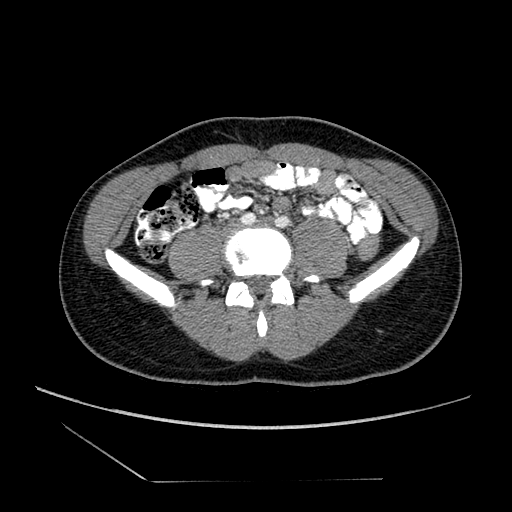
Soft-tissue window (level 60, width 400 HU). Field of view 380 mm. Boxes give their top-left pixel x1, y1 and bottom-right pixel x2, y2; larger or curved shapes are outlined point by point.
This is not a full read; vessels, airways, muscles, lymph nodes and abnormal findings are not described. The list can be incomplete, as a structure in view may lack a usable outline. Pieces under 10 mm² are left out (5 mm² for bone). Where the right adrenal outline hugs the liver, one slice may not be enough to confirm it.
Transverse CT slice, boy, 15 years old, with intravenous and oral contrast.
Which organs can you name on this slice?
Large intestine and small intestine.
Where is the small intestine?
Outline [254, 158, 347, 172, 378, 204, 382, 213, 379, 231, 352, 242, 338, 221, 300, 213, 301, 205, 319, 204, 325, 199, 323, 195, 306, 188, 276, 191, 254, 182, 242, 183, 235, 189, 253, 198, 250, 206, 206, 212, 187, 174].
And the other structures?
Large intestine: outline [180, 175, 184, 177, 198, 201, 201, 220, 197, 226, 179, 232, 171, 240, 167, 255, 161, 263, 150, 264, 141, 258, 136, 248, 133, 235, 135, 218, 148, 195, 158, 185, 170, 182]; x1=356 y1=234 x2=379 y2=261
Bones: outline [108, 250, 112, 251, 145, 274, 164, 284, 173, 297, 173, 304, 164, 305, 160, 303, 130, 281, 120, 276, 112, 268, 106, 258, 106, 252]; x1=202 y1=280 x2=210 y2=285; outline [245, 230, 270, 230, 279, 234, 288, 243, 290, 258, 281, 275, 288, 281, 293, 295, 293, 302, 290, 305, 272, 301, 271, 284, 279, 277, 278, 275, 264, 273, 238, 275, 234, 271, 227, 257, 226, 248, 228, 242, 236, 234] with a hole [238, 249, 246, 256, 246, 259, 241, 263, 237, 261, 235, 256]; x1=226 y1=282 x2=253 y2=307; x1=257 y1=313 x2=267 y2=335; x1=307 y1=276 x2=318 y2=281; outline [413, 238, 416, 238, 418, 240, 418, 245, 409, 263, 394, 276, 368, 293, 362, 299, 358, 301, 352, 301, 350, 299, 349, 292, 358, 283, 385, 264]
Skin surface: outline [228, 116, 303, 116, 331, 122, 400, 154, 434, 182, 455, 227, 461, 258, 461, 289, 446, 332, 423, 358, 390, 375, 329, 387, 277, 383, 194, 385, 165, 383, 125, 373, 98, 358, 78, 338, 64, 311, 58, 270, 66, 228, 82, 195, 109, 170, 163, 138, 192, 124]